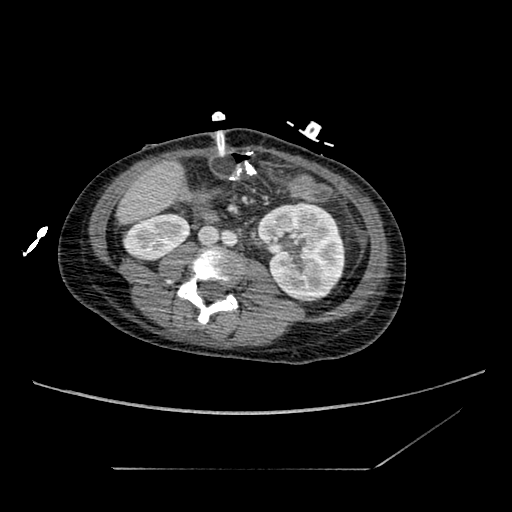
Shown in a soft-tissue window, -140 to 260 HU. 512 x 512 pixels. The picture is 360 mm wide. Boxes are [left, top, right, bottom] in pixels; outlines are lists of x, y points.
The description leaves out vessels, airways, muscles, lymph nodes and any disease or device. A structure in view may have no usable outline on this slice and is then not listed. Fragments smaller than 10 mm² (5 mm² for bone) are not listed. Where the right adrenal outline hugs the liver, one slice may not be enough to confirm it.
Transverse CT slice, female aged 15, IV contrast given.
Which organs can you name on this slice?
Liver, right kidney, small intestine, duodenum and left kidney.
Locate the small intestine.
At [178, 185, 220, 205]; [209, 150, 260, 180]; [283, 172, 333, 202]; 14.7 cm².
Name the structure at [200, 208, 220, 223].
Duodenum.
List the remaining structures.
- Liver: outline 167,160 176,161 183,168 182,186 175,199 155,213 128,223 119,222 116,218 116,211 127,190 149,168; 13.1 cm²
- Right kidney: [123, 214, 189, 259]; 10.8 cm²
- Left kidney: outline 298,203 311,204 328,213 337,226 343,248 343,263 336,284 323,297 312,301 291,297 276,282 270,271 273,254 258,233 260,221 269,212 280,206; 31.5 cm²
- Bones: outline 208,250 214,250 219,253 220,257 212,265 214,268 218,268 218,275 226,279 214,277 209,277 206,279 197,278 195,281 197,294 200,297 203,305 207,308 217,301 224,300 229,295 234,297 237,306 231,310 220,310 213,312 209,315 205,323 201,323 198,320 200,308 188,299 179,296 178,291 182,285 194,277 196,273 193,268 194,262
- Skin surface: outline 230,128 264,132 343,164 363,178 389,208 405,252 403,292 388,326 363,349 337,359 301,365 214,357 169,349 113,326 82,304 64,283 58,264 60,231 76,199 93,178 118,160 150,144 210,130 226,132